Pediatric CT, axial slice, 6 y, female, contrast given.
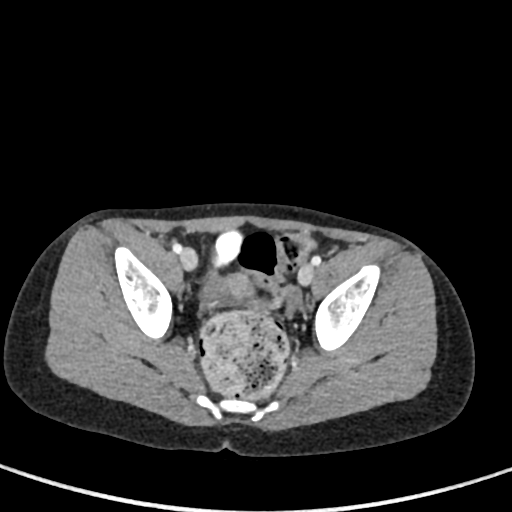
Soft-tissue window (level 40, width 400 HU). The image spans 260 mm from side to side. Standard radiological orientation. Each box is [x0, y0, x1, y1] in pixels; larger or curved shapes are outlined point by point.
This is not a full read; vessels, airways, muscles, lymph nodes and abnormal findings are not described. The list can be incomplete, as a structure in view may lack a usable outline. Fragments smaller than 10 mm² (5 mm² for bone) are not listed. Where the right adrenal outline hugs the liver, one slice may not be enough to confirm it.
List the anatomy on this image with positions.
| Structure | Location |
|---|---|
| Small intestine | [207, 229, 244, 270] |
| Large intestine | outline 253,231 298,232 314,238 317,243 314,254 301,264 285,283 284,302 276,311 242,307 259,296 253,280 237,267 240,246 244,238 |
| Urinary bladder | [199, 270, 227, 302] |
| Rectum | outline 239,309 260,309 273,314 281,321 287,335 287,365 274,390 263,399 239,399 217,393 206,380 200,364 198,344 202,324 212,316 |
| Uterus and cervix | outline 236,272 244,273 249,277 257,290 257,296 254,299 241,305 215,308 213,306 214,304 224,299 229,293 229,285 226,276 228,274 |
| Gonad (ovary) | [285, 283, 301, 315] |
| Skeleton | outline 119,247 128,249 161,282 170,297 170,320 167,329 158,338 150,337 142,331 127,306 116,269 115,252; [197, 396, 220, 418]; [220, 400, 255, 411]; outline 274,402 277,403 277,407 275,409 265,411 259,419 252,419 257,412 262,412; outline 368,265 375,265 379,269 379,275 367,309 356,328 340,346 333,350 324,349 320,345 315,330 315,318 320,304 334,289 |
| Outer skin contour | outline 225,202 284,204 334,214 394,232 426,253 455,289 471,331 473,382 461,411 434,431 380,448 330,457 258,460 226,452 153,449 84,431 38,414 15,394 1,373 1,338 26,276 57,236 79,219 100,210 |